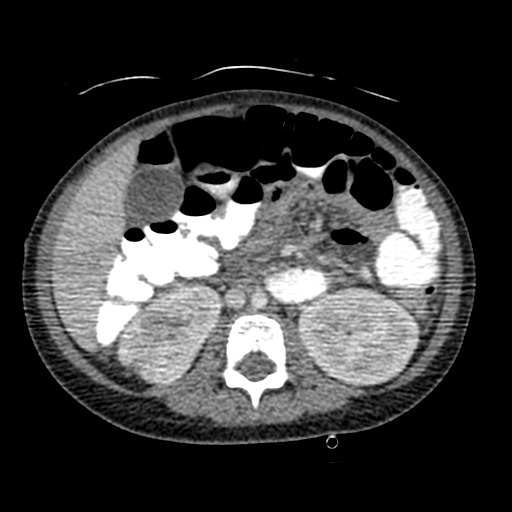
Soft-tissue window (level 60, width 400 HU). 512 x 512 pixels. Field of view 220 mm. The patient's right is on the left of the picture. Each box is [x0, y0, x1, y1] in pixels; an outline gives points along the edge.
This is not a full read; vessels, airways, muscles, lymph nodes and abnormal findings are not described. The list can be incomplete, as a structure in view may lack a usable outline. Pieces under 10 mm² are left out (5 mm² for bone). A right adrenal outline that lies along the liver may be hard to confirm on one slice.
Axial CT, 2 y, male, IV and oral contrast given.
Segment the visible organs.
| Organ or tissue | Where |
|---|---|
| Liver | outline 136,138 135,160 123,190 123,227 95,320 98,349 89,351 75,340 56,306 52,281 54,246 62,222 90,173 |
| Large bowel | outline 258,103 296,108 353,126 408,168 418,180 441,233 438,278 411,287 389,287 379,282 375,267 377,245 383,237 398,230 399,219 394,180 369,155 336,155 322,168 308,170 293,164 290,150 286,147 275,161 262,160 246,172 264,190 259,216 248,235 230,251 222,249 215,236 204,240 219,254 218,269 203,277 166,283 129,319 111,344 101,344 97,338 98,312 127,221 148,223 169,218 178,209 184,192 183,181 172,171 138,163 140,142 180,120 203,114 240,117 250,105; outline 360,265 367,266 370,269 373,281 360,281 335,287 306,303 298,305 283,305 277,302 263,283 271,275 295,268 308,267 323,273 329,273 338,269 353,270 |
| Right kidney | outline 188,285 207,286 221,299 219,315 193,361 175,381 151,383 135,376 118,358 120,335 160,296 |
| Gallbladder | [124, 168, 182, 221] |
| Small bowel | outline 286,150 290,165 303,172 321,171 341,156 368,158 391,180 396,229 357,252 338,253 328,243 329,220 326,213 316,205 308,205 299,213 289,233 271,250 255,256 242,255 240,248 260,221 266,194 264,182 250,173 262,163 274,165; outline 433,283 437,283 438,285 437,292 433,311 429,318 426,320 419,319 406,307 389,295 389,292 392,290 406,290 419,288 |
| Left kidney | outline 352,286 368,287 392,299 415,318 418,328 415,349 401,371 390,379 364,386 342,381 319,367 304,347 297,328 298,318 309,304 326,294 |
| Bone | outline 255,314 264,315 279,324 285,348 284,366 287,374 286,379 279,387 265,388 261,392 255,407 248,391 242,387 227,385 223,374 228,367 226,351 231,325 242,316 with a hole 252,349 260,349 265,352 277,365 274,373 257,382 249,381 232,368 |
| Body surface (skin) | outline 239,89 310,96 366,116 402,140 437,174 463,216 473,249 475,291 461,347 440,382 416,405 386,423 335,437 275,443 198,445 154,439 117,427 80,404 52,376 34,346 22,299 23,253 30,226 52,188 87,150 125,122 168,104 |